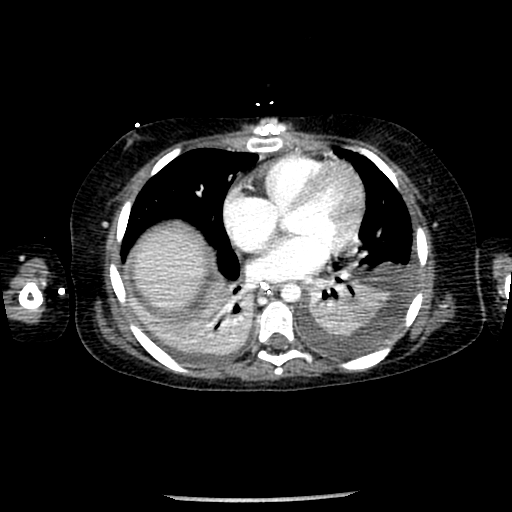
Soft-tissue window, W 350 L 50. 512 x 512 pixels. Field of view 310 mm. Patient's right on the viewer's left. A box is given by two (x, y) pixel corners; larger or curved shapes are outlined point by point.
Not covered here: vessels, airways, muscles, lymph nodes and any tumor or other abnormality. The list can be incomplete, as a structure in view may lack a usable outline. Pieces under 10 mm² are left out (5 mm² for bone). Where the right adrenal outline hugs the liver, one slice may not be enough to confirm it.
Pediatric CT, axial slice, 8-year-old female, with intravenous contrast.
Structures:
[{"structure": "spinal canal", "location": ["(268, 332)-(289, 348)"]},
{"structure": "right lung", "location": ["outline (200, 148) (256, 156) (252, 164) (227, 177) (229, 185) (221, 206) (223, 228) (239, 265) (239, 273) (232, 279) (220, 270) (218, 250) (204, 232) (182, 217) (155, 221) (142, 230) (126, 249) (124, 247) (130, 214) (144, 186) (174, 159) with a hole (201, 184) (204, 190) (199, 198) (195, 191)"]},
{"structure": "left lung", "location": ["outline (348, 150) (372, 162) (393, 185) (405, 204) (411, 224) (411, 245) (406, 262) (388, 260) (370, 265) (364, 261) (368, 252) (359, 233) (366, 210) (366, 192) (362, 179) (351, 162) (339, 154) (340, 151)"]},
{"structure": "heart", "location": ["outline (291, 151) (331, 154) (354, 168) (364, 190) (361, 223) (354, 239) (341, 254) (305, 277) (286, 281) (252, 277) (226, 230) (224, 200) (232, 186) (251, 168)"]},
{"structure": "esophagus", "location": ["(257, 282)-(275, 297)"]},
{"structure": "liver", "location": ["outline (172, 225) (187, 228) (203, 242) (206, 250) (206, 271) (201, 287) (190, 304) (179, 310) (167, 311) (154, 306) (143, 295) (134, 278) (132, 264) (137, 247) (151, 232)"]},
{"structure": "bones", "location": ["(19, 282)-(42, 309)", "outline (112, 265) (115, 267) (123, 284) (125, 294) (124, 300) (122, 302) (116, 295) (111, 283) (110, 267)", "outline (127, 202) (129, 202) (130, 205) (127, 223) (123, 235) (118, 240) (117, 222) (122, 208)", "outline (131, 326) (135, 326) (184, 371) (178, 371) (169, 368) (157, 360) (139, 342) (132, 331)", "outline (176, 149) (179, 150) (178, 153) (153, 174) (151, 172) (157, 162) (165, 155)", "(247, 138)-(282, 152)", "outline (291, 350) (296, 350) (302, 354) (307, 355) (310, 359) (307, 359) (304, 356) (298, 356) (290, 358) (280, 365) (276, 365) (258, 356) (258, 354) (261, 351) (264, 351) (269, 355) (278, 356) (281, 354) (286, 354)", "(259, 302)-(293, 341)", "(276, 368)-(281, 373)", "outline (385, 349) (387, 349) (388, 351) (383, 358) (377, 363) (368, 367) (360, 369) (349, 369) (343, 365) (363, 356)", "outline (363, 149) (373, 153) (393, 172) (397, 180) (396, 186) (384, 172) (361, 151)", "outline (418, 294) (421, 294) (422, 297) (420, 307) (413, 321) (409, 325) (407, 325) (407, 312) (414, 298)", "(417, 229)-(427, 264)", "(504, 276)-(510, 297)"]},
{"structure": "skin surface", "location": ["outline (262, 114) (372, 116) (393, 122) (420, 139) (458, 183) (477, 231) (485, 237) (510, 238) (510, 301) (500, 324) (452, 355) (403, 373) (370, 381) (294, 391) (198, 391) (170, 387) (108, 367) (91, 354) (73, 331) (43, 342) (28, 342) (15, 335) (1, 299) (1, 253) (24, 244) (41, 244) (64, 256) (70, 244) (70, 216) (76, 194) (93, 166) (123, 135) (139, 125) (167, 118) (243, 118)"]}]